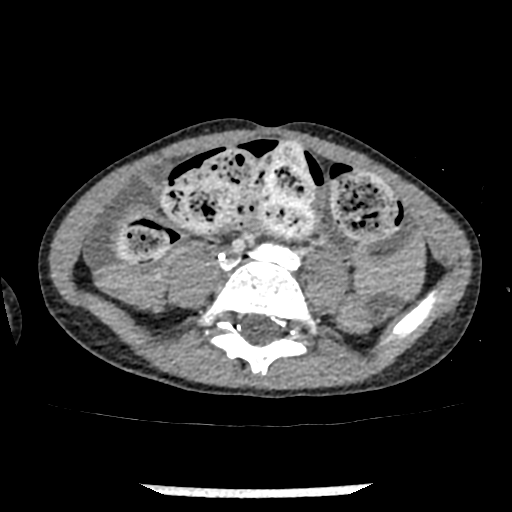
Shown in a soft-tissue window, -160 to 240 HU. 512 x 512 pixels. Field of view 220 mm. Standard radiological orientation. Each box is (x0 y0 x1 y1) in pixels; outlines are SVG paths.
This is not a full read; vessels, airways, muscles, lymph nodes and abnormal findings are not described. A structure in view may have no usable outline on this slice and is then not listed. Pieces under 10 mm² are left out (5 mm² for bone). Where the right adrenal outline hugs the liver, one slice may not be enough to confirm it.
Pediatric CT, axial slice, male, 6 years old, with intravenous contrast.
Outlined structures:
[{"structure": "small intestine", "location": ["outline M161 159L168 162V166L162 180L158 202L153 206H140L133 209L121 220L117 228L113 240V251L125 266L113 269L91 267L84 259L83 245L95 214L107 198L129 177L144 166Z", "outline M409 213L424 242L423 279L417 293L394 316L376 324L354 289V263L348 257L326 248L320 239L319 230L323 224L329 223L353 242L374 244L397 233Z"]},
{"structure": "large intestine", "location": ["outline M257 137H280L300 142L326 169L330 162L339 160L378 175L393 188L403 203L401 226L382 239L371 242L354 240L343 234L336 224L328 191L318 225L300 241H283L251 227L216 234L192 233L184 237L148 264L166 265L169 269L165 306L159 313L118 299L95 284L92 278L95 272L147 266L122 261L116 254L115 240L123 221L133 211L149 209L160 214L163 212L160 198L170 167L202 150Z", "(337 293 371 333)"]},
{"structure": "bones", "location": ["outline M251 262L270 263L290 276L297 283L302 294L308 319L239 312L231 309L222 310L206 319L231 276Z", "outline M221 335L237 336L252 346L257 347H262L278 340H293L300 343L304 347V350L302 353L297 355L280 356L272 361L263 373L255 372L245 359L240 357H230L221 347L214 343L213 339L216 336Z", "outline M429 296H433L434 300L423 320L414 329L405 335H399L396 333L394 331L395 326L407 314Z"]},
{"structure": "skin surface", "location": ["outline M227 118L265 128L306 122L342 132L404 168L444 198L467 221L481 257L479 291L463 334L442 359L414 377L359 393L321 397L219 395L174 387L115 367L77 343L58 324L42 297L38 259L46 230L64 203L93 176L143 146L189 126Z"]}]